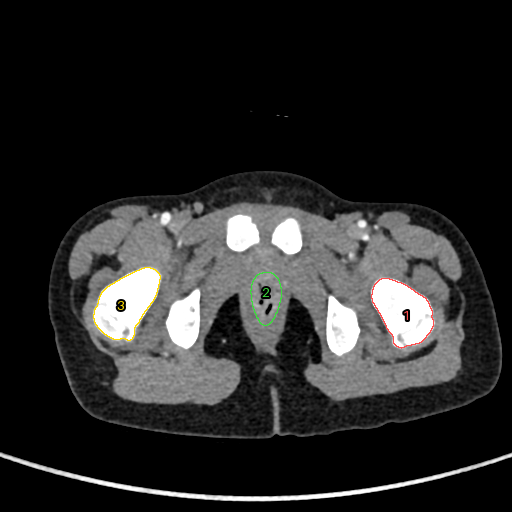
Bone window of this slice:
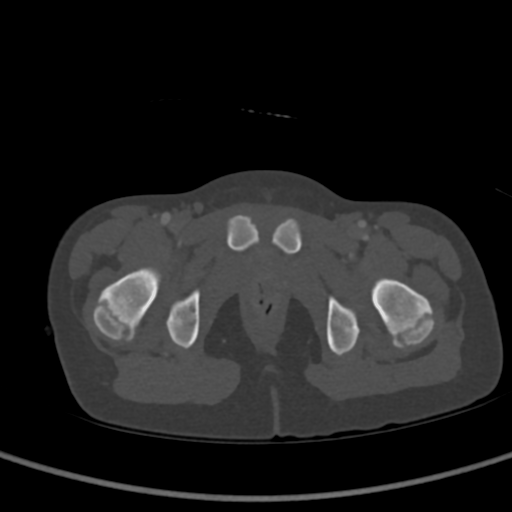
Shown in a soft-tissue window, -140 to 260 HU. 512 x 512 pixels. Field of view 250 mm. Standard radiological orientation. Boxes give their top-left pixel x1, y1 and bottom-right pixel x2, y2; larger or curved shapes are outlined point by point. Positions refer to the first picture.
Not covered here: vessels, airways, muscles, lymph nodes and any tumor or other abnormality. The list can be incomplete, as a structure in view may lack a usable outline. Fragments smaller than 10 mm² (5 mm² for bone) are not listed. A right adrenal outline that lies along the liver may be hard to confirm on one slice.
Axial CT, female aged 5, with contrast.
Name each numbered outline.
1: upper left femur
2: rectum
3: upper right femur
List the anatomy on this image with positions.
- Upper right femur: outline [144, 267, 153, 268, 160, 275, 156, 295, 135, 326, 132, 339, 113, 339, 104, 334, 94, 322, 93, 314, 99, 296, 110, 284]; area 7.6 cm²
- Rectum: x1=250 y1=272 x2=281 y2=325; area 3.1 cm²
- Upper left femur: outline [381, 278, 401, 282, 428, 301, 432, 310, 433, 326, 421, 342, 401, 348, 393, 343, 393, 337, 386, 328, 371, 298, 373, 286]; area 7.1 cm²
- Remaining bones: x1=166 y1=289 x2=200 y2=348; x1=226 y1=214 x2=259 y2=251; x1=272 y1=218 x2=302 y2=254; x1=326 y1=296 x2=359 y2=355
- Body surface (skin): outline [247, 171, 297, 174, 345, 198, 413, 203, 448, 218, 471, 246, 493, 300, 501, 340, 501, 367, 492, 388, 467, 405, 423, 419, 309, 437, 210, 440, 127, 428, 102, 421, 87, 412, 66, 379, 48, 311, 50, 269, 64, 234, 79, 217, 106, 202, 131, 196, 185, 192, 218, 178]